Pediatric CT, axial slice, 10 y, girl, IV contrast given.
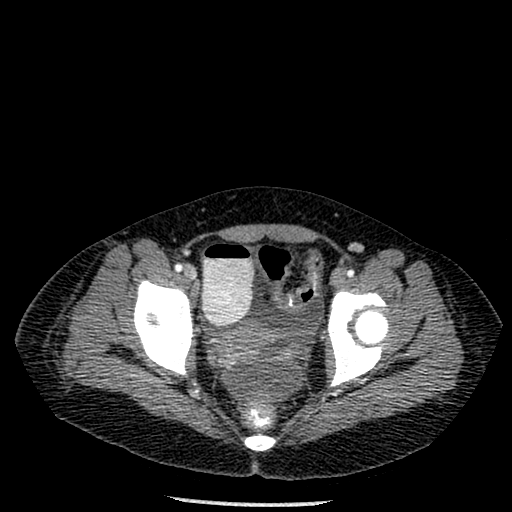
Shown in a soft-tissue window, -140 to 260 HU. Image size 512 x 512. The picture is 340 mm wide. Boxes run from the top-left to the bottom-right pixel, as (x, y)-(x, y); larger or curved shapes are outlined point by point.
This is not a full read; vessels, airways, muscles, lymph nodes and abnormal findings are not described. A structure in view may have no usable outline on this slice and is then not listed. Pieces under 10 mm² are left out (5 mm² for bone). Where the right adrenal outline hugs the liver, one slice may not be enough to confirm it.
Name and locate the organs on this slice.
- Small intestine: outline (222, 241) (239, 242) (249, 247) (256, 270) (256, 296) (252, 312) (247, 318) (228, 327) (213, 328) (205, 322) (200, 312) (200, 253) (205, 245)
- Large intestine: outline (282, 345) (298, 359) (302, 368) (301, 384) (293, 397) (286, 401) (258, 401) (241, 399) (227, 392) (221, 378) (223, 371) (242, 366) (270, 348); outline (264, 243) (283, 246) (291, 251) (294, 261) (287, 277) (288, 283) (298, 279) (305, 271) (309, 248) (315, 248) (320, 252) (323, 271) (319, 293) (315, 302) (304, 313) (289, 314) (276, 305) (255, 256) (256, 248)
- Rectum: (240, 403)-(276, 432)
- Uterus and cervix: (204, 320)-(274, 369)
- Left femoral head: (356, 312)-(387, 343)
- Other bones: outline (146, 280) (162, 287) (178, 289) (188, 300) (192, 336) (184, 362) (185, 372) (182, 374) (159, 365) (148, 357) (134, 325) (138, 289); (245, 435)-(275, 450); outline (341, 291) (352, 294) (375, 293) (383, 300) (384, 305) (382, 306) (372, 304) (361, 309) (357, 308) (346, 324) (346, 329) (356, 344) (364, 348) (378, 346) (381, 352) (379, 359) (372, 368) (356, 378) (332, 385) (336, 367) (328, 324) (333, 299)
- Skin surface: outline (246, 186) (304, 190) (375, 218) (455, 262) (473, 279) (493, 306) (499, 319) (499, 331) (483, 372) (455, 415) (421, 449) (376, 469) (331, 479) (274, 481) (261, 477) (208, 475) (160, 465) (105, 443) (61, 419) (39, 391) (18, 349) (16, 331) (32, 299) (59, 268) (91, 244) (143, 218) (215, 192)